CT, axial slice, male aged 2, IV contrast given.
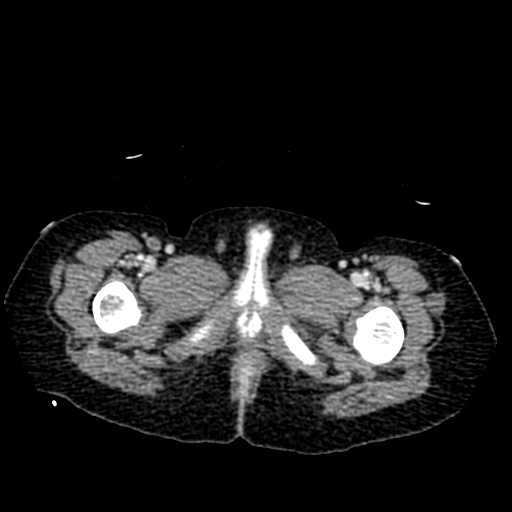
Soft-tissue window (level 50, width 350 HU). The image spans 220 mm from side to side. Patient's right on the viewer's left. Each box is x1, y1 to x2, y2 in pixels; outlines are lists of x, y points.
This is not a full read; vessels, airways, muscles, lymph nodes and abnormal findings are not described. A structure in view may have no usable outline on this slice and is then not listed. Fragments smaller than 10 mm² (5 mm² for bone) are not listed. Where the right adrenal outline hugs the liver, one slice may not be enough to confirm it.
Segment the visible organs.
Upper right femur: x1=92 y1=281 x2=140 y2=332
Upper left femur: x1=353 y1=306 x2=404 y2=363
Remaining bones: x1=190 y1=328 x2=207 y2=343; outline [284, 326, 287, 326, 300, 339, 313, 355, 313, 363, 304, 363, 290, 350, 282, 334]
Body surface (skin): outline [231, 206, 273, 207, 312, 218, 333, 234, 344, 252, 357, 250, 366, 240, 389, 236, 430, 244, 456, 259, 481, 299, 493, 329, 493, 346, 487, 363, 457, 411, 438, 425, 412, 435, 334, 453, 302, 454, 259, 447, 240, 436, 225, 443, 189, 443, 148, 435, 95, 417, 46, 392, 35, 382, 16, 344, 4, 296, 26, 253, 46, 226, 84, 211, 127, 211, 153, 216, 166, 224, 172, 236, 184, 237, 199, 216]